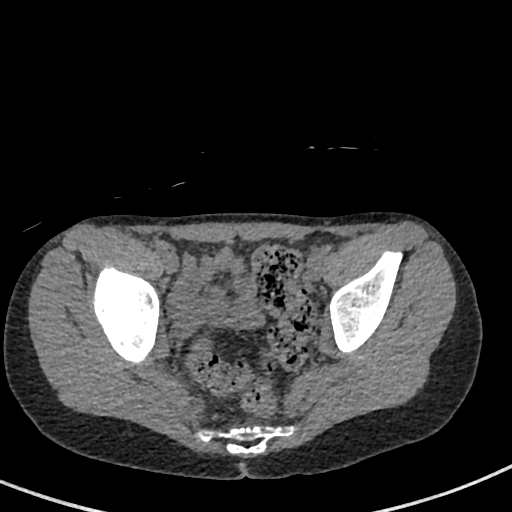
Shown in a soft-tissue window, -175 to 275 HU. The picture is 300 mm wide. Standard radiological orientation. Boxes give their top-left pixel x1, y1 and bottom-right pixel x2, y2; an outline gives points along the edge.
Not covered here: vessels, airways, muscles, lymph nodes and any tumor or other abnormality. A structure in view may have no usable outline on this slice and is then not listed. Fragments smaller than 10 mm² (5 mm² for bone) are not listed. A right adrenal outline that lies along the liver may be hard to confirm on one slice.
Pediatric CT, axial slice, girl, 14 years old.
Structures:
[{"structure": "small intestine", "location": ["outline [223, 246, 229, 246, 239, 259, 247, 262, 253, 292, 266, 321, 256, 329, 217, 325, 203, 327, 178, 344, 172, 335, 166, 297, 184, 272, 195, 266, 203, 256, 213, 258] with a hole [224, 269, 231, 271, 237, 298, 230, 297, 212, 281, 213, 274]"]},
{"structure": "large intestine", "location": ["outline [267, 242, 295, 246, 305, 253, 304, 280, 315, 307, 316, 329, 311, 364, 295, 374, 281, 367, 275, 372, 273, 382, 279, 399, 278, 410, 273, 418, 260, 420, 245, 411, 236, 397, 219, 400, 199, 389, 188, 377, 183, 358, 198, 334, 209, 333, 214, 337, 215, 350, 225, 362, 230, 365, 242, 357, 251, 368, 255, 366, 268, 316, 258, 300, 250, 254, 254, 248]"]},
{"structure": "bones", "location": ["outline [107, 267, 141, 278, 154, 289, 158, 299, 159, 312, 154, 343, 138, 362, 125, 359, 113, 348, 95, 313, 96, 283, 100, 273]", "outline [261, 424, 266, 425, 269, 429, 278, 428, 281, 426, 290, 426, 293, 428, 293, 430, 289, 435, 274, 435, 268, 438, 265, 441, 264, 449, 256, 453, 233, 453, 228, 450, 227, 446, 228, 444, 234, 444, 248, 449, 252, 446, 257, 446, 264, 440, 265, 438, 263, 435, 253, 438, 250, 437, 247, 439, 236, 439, 229, 436, 213, 437, 207, 441, 204, 441, 198, 436, 199, 432, 203, 430, 208, 432, 219, 431, 223, 434, 229, 434, 230, 431, 235, 428, 238, 430, 240, 428, 249, 428, 251, 430, 254, 427]", "outline [386, 251, 400, 252, 401, 259, 383, 316, 365, 341, 354, 350, 343, 352, 334, 337, 329, 307, 331, 300, 339, 289, 367, 273]"]},
{"structure": "skin surface", "location": ["outline [225, 212, 301, 216, 400, 212, 417, 216, 433, 226, 463, 262, 473, 284, 481, 317, 481, 349, 475, 376, 450, 419, 419, 441, 349, 467, 282, 479, 214, 481, 153, 473, 90, 459, 47, 438, 17, 402, 1, 368, 1, 324, 14, 286, 32, 256, 61, 231, 96, 216, 189, 216]"]}]